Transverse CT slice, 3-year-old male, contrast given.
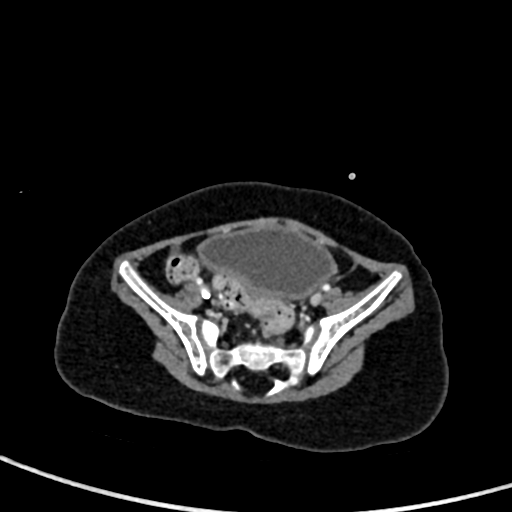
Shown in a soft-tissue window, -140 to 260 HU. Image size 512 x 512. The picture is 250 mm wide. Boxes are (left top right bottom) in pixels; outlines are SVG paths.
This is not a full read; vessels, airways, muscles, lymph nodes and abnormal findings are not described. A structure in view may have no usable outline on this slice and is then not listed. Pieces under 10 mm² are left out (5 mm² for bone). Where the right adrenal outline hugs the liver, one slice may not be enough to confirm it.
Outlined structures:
Large intestine: (165 254 200 285); outline M220 274L233 277L258 296L284 301L294 313L295 321L293 326L284 334L266 338L261 333L259 321L251 314L220 308L210 285L212 277Z; about 8.5 cm² on this slice
Urinary bladder: outline M266 226L295 230L321 245L333 258L335 268L332 273L306 297L261 295L229 273L212 271L198 256L200 244L208 238Z; about 16.8 cm² on this slice
Skeleton: outline M124 261L128 263L129 267L142 282L164 303L176 311L196 317L195 334L202 347L206 362L202 374L198 373L193 368L186 348L174 328L129 285L120 273V266Z; (202 320 218 346); outline M248 345L279 348L284 351L301 350L305 358L303 366L297 375L296 382L290 383L275 393L268 394L275 385L276 380L286 382L290 379L292 368L284 360L274 361L262 369L255 370L244 363H235L221 377L214 372L210 364V355L213 351L218 349L231 351L235 348Z; (233 382 239 390); (306 327 313 341); outline M395 271L401 276L382 301L337 340L319 369L311 374L308 371V364L312 347L322 330L320 320L350 308L373 291Z
Outer skin contour: outline M241 180L273 182L338 194L377 215L412 246L427 270L439 300L449 369L445 401L434 420L420 433L398 443L370 449L312 453L247 433L209 430L119 411L78 393L61 377L54 358L56 331L70 286L89 255L120 227L170 200L209 185Z